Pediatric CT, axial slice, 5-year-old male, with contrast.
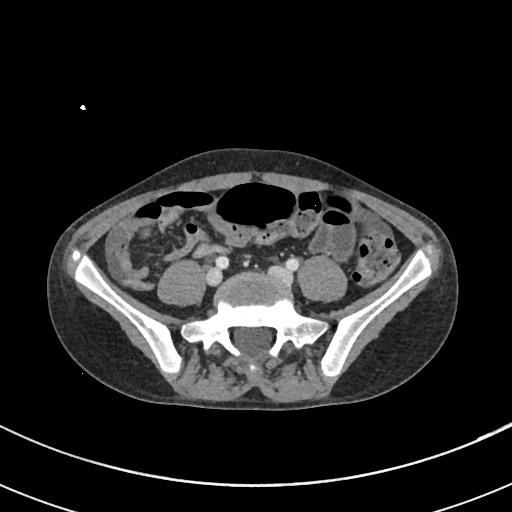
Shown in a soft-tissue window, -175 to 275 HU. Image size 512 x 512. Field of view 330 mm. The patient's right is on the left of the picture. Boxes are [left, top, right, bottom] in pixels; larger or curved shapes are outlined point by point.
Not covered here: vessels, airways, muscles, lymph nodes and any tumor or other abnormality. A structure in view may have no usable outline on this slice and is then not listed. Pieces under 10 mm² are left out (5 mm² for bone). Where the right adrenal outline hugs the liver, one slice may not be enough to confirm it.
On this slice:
[{"structure": "small intestine", "location": ["outline 182,189 210,192 214,196 213,213 220,221 257,232 243,247 229,245 224,236 209,222 205,211 187,209 166,226 163,234 154,223 148,237 141,238 138,229 127,245 130,263 135,268 146,265 147,274 141,279 154,287 136,290 122,285 113,277 106,261 105,239 108,232 121,219 150,200 166,192", "outline 188,221 195,222 208,235 209,241 199,241 187,254 176,259 165,260 164,257 168,253 180,248 186,242 187,237 184,230 184,225", "outline 330,193 343,193 353,198 381,218 389,226 393,234 386,229 372,225 364,227 358,222 354,226 353,250 347,258 340,259 335,257 327,250 318,253 311,252 308,248 324,214 325,198"]},
{"structure": "large intestine", "location": ["[192, 243, 232, 257]", "outline 246,180 266,181 288,187 295,192 309,189 317,191 323,201 323,209 317,223 304,237 287,235 269,244 256,243 254,239 263,231 261,229 228,223 214,212 218,197 230,186", "[350, 228, 400, 287]"]},
{"structure": "skeleton", "location": ["[72, 251, 80, 260]", "outline 84,256 87,257 109,287 126,303 166,327 173,347 181,359 176,372 167,372 161,368 149,343 137,326 125,314 75,278 76,269", "outline 284,299 291,303 297,314 324,324 325,330 311,343 304,343 297,347 288,339 277,353 272,355 270,350 276,342 277,330 265,325 236,325 227,328 230,343 239,352 238,355 217,340 206,349 200,339 189,341 185,337 186,326 215,315 221,301 234,308 250,305 272,306", "outline 419,250 429,261 430,274 408,288 377,313 356,337 339,373 327,376 323,372 321,362 340,321 380,298 399,279"]},
{"structure": "outer skin contour", "location": ["outline 223,148 282,150 317,158 408,204 440,228 455,259 455,316 441,347 413,376 381,395 352,403 285,410 212,409 130,397 94,378 70,356 52,324 46,289 52,252 62,234 94,207 163,168 195,154"]}]